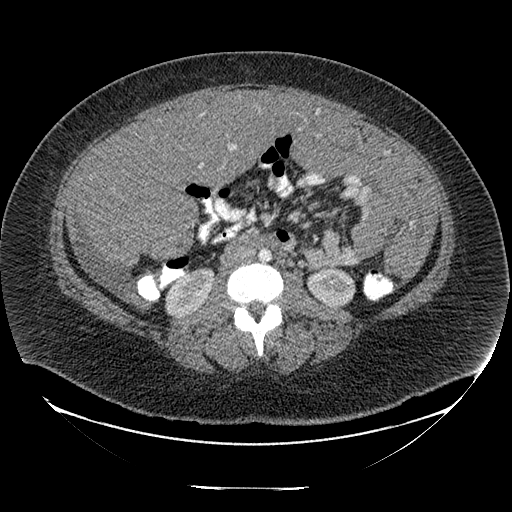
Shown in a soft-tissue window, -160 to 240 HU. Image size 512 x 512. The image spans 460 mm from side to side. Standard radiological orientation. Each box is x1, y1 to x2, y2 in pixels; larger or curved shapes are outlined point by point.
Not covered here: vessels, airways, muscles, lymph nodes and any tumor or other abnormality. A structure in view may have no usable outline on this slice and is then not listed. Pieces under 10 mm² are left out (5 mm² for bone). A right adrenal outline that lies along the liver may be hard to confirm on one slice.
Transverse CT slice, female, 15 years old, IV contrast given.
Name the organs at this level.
Large intestine, right kidney, small intestine and left kidney.
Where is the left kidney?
Outline [324, 269, 343, 270, 353, 279, 355, 292, 353, 297, 347, 303, 338, 307, 331, 307, 318, 299, 309, 289, 307, 285, 309, 276].
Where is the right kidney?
Outline [203, 267, 210, 268, 214, 273, 213, 283, 205, 301, 197, 309, 187, 315, 179, 317, 168, 315, 165, 309, 165, 300, 170, 288, 175, 282, 185, 275].
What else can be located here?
Large intestine: outline [180, 255, 188, 257, 189, 268, 166, 286, 160, 292, 159, 296, 153, 301, 147, 301, 141, 298, 137, 293, 136, 288, 138, 279, 147, 272, 160, 267, 167, 260]; outline [369, 267, 376, 268, 389, 277, 395, 283, 397, 287, 396, 291, 377, 301, 369, 300, 365, 296, 362, 288, 363, 277]
Small intestine: outline [191, 181, 212, 187, 218, 187, 224, 183, 230, 185, 232, 192, 228, 203, 231, 206, 251, 208, 256, 205, 257, 213, 253, 225, 223, 242, 212, 245, 205, 245, 199, 242, 197, 238, 198, 226, 205, 214, 201, 208, 201, 203, 182, 189]; outline [286, 131, 290, 131, 294, 136, 293, 145, 285, 164, 290, 180, 293, 182, 300, 174, 311, 171, 320, 173, 326, 179, 320, 184, 303, 186, 288, 196, 281, 197, 268, 188, 268, 170, 259, 167, 257, 160, 261, 152, 272, 143, 274, 138]; outline [348, 174, 355, 174, 360, 177, 373, 190, 368, 218, 358, 236, 359, 260, 357, 264, 331, 265, 311, 271, 307, 267, 306, 259, 298, 253, 280, 253, 273, 250, 270, 240, 274, 231, 279, 228, 286, 228, 293, 232, 299, 251, 307, 247, 319, 247, 327, 228, 335, 230, 339, 234, 341, 249, 343, 246, 352, 246, 351, 234, 360, 221, 361, 213, 347, 200, 341, 199, 339, 196, 345, 187, 341, 181]
Skeleton: outline [252, 264, 269, 266, 278, 272, 282, 279, 283, 287, 281, 292, 268, 302, 253, 299, 242, 303, 233, 299, 228, 293, 228, 281, 231, 274, 242, 266, 249, 266]; outline [269, 304, 276, 305, 280, 309, 281, 321, 278, 325, 269, 330, 264, 335, 262, 353, 261, 355, 259, 355, 252, 333, 250, 331, 244, 331, 240, 329, 235, 324, 234, 311, 238, 307, 245, 307, 248, 314, 257, 324, 260, 322]
Outer skin contour: outline [246, 50, 310, 54, 374, 74, 421, 102, 440, 119, 462, 147, 494, 204, 511, 274, 510, 292, 496, 343, 488, 362, 477, 376, 451, 383, 386, 411, 340, 423, 204, 425, 128, 411, 30, 365, 22, 358, 2, 296, 0, 239, 2, 216, 8, 199, 38, 144, 69, 110, 118, 78, 185, 56]